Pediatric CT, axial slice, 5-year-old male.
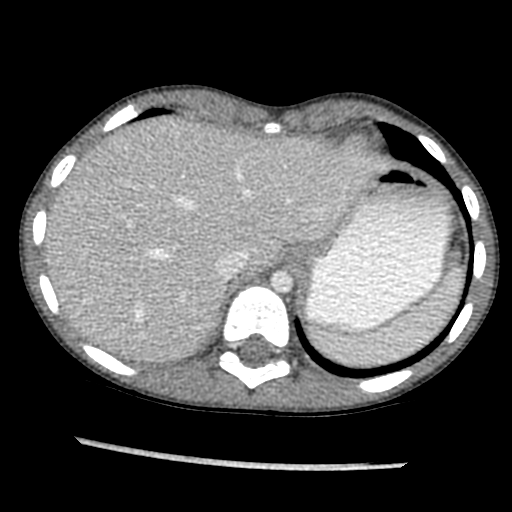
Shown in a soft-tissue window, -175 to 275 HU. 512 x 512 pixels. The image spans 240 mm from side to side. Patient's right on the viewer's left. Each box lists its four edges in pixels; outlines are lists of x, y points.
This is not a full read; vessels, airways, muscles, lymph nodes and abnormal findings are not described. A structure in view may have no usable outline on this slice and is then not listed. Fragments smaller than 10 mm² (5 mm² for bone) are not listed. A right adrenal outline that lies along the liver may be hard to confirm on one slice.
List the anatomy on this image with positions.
Liver: outline (165, 115) (189, 116) (239, 134) (310, 134) (353, 150) (390, 156) (394, 162) (371, 178) (319, 249) (287, 254) (241, 274) (231, 282) (201, 346) (182, 359) (156, 362) (113, 353) (76, 329) (57, 300) (48, 266) (46, 238) (52, 204) (78, 162) (108, 135) (137, 122); 115.9 cm². Right lung at left=139, top=108, right=166, bottom=118. Spinal canal: left=239, top=336, right=270, bottom=366. Left lung at outline (298, 325) (308, 344) (323, 358) (339, 366) (356, 370) (370, 370) (381, 368) (405, 360) (428, 346) (440, 335) (442, 335) (439, 342) (429, 352) (408, 365) (398, 369) (385, 371) (382, 373) (376, 373) (372, 375) (349, 376) (333, 373) (317, 363) (306, 350) (299, 334); outline (382, 123) (395, 126) (411, 134) (444, 168) (461, 196) (467, 219) (454, 196) (445, 185) (425, 170) (408, 161) (399, 159) (392, 154) (380, 129) (380, 124); 6.7 cm². The stomach is at outline (394, 167) (412, 168) (427, 174) (450, 196) (453, 221) (436, 285) (385, 327) (346, 333) (307, 322) (303, 310) (311, 263) (331, 244) (375, 178); 37.2 cm². Spleen at outline (455, 269) (461, 272) (461, 285) (447, 321) (432, 337) (404, 357) (377, 365) (349, 365) (326, 355) (307, 334) (311, 327) (348, 335) (377, 332) (421, 305); 11.7 cm². The heart is at left=346, top=121, right=384, bottom=151; 2.0 cm². Bones at left=33, top=211, right=46, bottom=244; left=39, top=275, right=58, bottom=312; left=51, top=155, right=75, bottom=186; outline (85, 345) (90, 345) (100, 349) (124, 365) (131, 368) (135, 372) (130, 375) (127, 375) (116, 373) (108, 369) (95, 361) (86, 353) (83, 348); left=103, top=105, right=137, bottom=131; outline (226, 352) (231, 352) (237, 356) (239, 361) (244, 366) (249, 368) (255, 369) (263, 367) (269, 363) (274, 364) (282, 360) (289, 366) (289, 371) (283, 376) (266, 380) (251, 388) (247, 386) (237, 376) (230, 373) (220, 365) (220, 357); outline (255, 286) (266, 288) (274, 293) (285, 308) (288, 337) (287, 342) (282, 346) (273, 344) (256, 332) (233, 341) (226, 339) (224, 336) (224, 326) (233, 301) (240, 292); left=264, top=123, right=279, bottom=133; outline (404, 370) (409, 370) (411, 372) (410, 375) (397, 385) (389, 389) (380, 392) (368, 392) (363, 390) (359, 386) (363, 381); left=418, top=135, right=445, bottom=162; left=448, top=303, right=472, bottom=341; left=462, top=186, right=479, bottom=219; left=474, top=242, right=486, bottom=278. Skin surface at outline (177, 84) (208, 86) (272, 105) (292, 104) (338, 92) (370, 94) (402, 108) (436, 132) (479, 184) (497, 235) (499, 263) (493, 300) (480, 326) (462, 350) (432, 377) (399, 397) (364, 409) (306, 417) (173, 407) (100, 377) (68, 353) (37, 312) (22, 276) (19, 230) (26, 201) (54, 155) (96, 115) (131, 94).